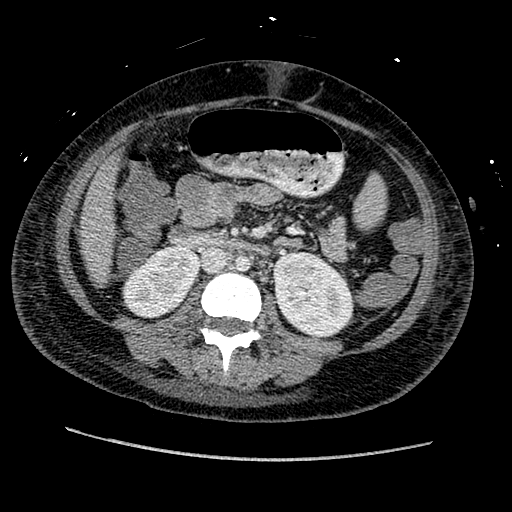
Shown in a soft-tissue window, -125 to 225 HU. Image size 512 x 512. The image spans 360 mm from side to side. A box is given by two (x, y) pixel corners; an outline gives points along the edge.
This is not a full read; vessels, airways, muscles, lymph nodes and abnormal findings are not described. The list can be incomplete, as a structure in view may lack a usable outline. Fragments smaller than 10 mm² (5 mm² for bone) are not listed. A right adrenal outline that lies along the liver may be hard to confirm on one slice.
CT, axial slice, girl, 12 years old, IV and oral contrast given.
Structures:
| Label | Position |
|---|---|
| Liver | outline (120, 149) (122, 152) (113, 188) (114, 240) (111, 270) (109, 279) (102, 288) (90, 279) (86, 271) (78, 242) (78, 226) (82, 205) (92, 177) (106, 157) |
| Spleen | (354, 171)-(388, 229) |
| Stomach | outline (226, 108) (304, 113) (326, 123) (337, 132) (344, 147) (344, 167) (339, 180) (321, 195) (301, 198) (264, 180) (232, 178) (206, 169) (190, 153) (186, 133) (195, 117) |
| Duodenum | outline (178, 226) (198, 228) (214, 232) (241, 240) (247, 244) (263, 244) (267, 246) (269, 250) (247, 251) (229, 247) (196, 249) (188, 245) (174, 243) (169, 239) (170, 231) |
| Small bowel | outline (186, 174) (199, 176) (210, 184) (225, 182) (234, 186) (246, 187) (262, 183) (281, 193) (283, 198) (264, 206) (240, 202) (228, 224) (218, 224) (212, 227) (188, 225) (181, 221) (176, 194) (176, 183); (274, 236)-(302, 247); (318, 216)-(347, 262) |
| Large bowel | outline (133, 152) (140, 152) (156, 174) (168, 183) (175, 197) (176, 213) (165, 226) (154, 251) (124, 279) (114, 282) (112, 275) (116, 248) (122, 233) (123, 209) (120, 194); outline (406, 218) (419, 218) (424, 223) (424, 247) (417, 274) (405, 294) (391, 307) (384, 310) (367, 309) (357, 301) (359, 284) (365, 276) (382, 275) (389, 270) (394, 247) (388, 236) (388, 228) (392, 223) |
| Right kidney | outline (168, 246) (183, 246) (195, 252) (199, 258) (197, 275) (184, 299) (170, 311) (153, 318) (136, 315) (124, 301) (123, 291) (126, 281) (153, 254) |
| Left kidney | outline (292, 252) (317, 256) (346, 283) (351, 295) (352, 311) (348, 322) (337, 332) (328, 336) (306, 334) (291, 324) (281, 311) (275, 292) (274, 267) (281, 256) |
| Bone | (201, 273)-(261, 321); outline (204, 328) (206, 328) (209, 331) (219, 332) (226, 337) (231, 337) (236, 334) (245, 333) (251, 330) (257, 332) (259, 337) (253, 339) (247, 347) (238, 346) (234, 348) (230, 355) (228, 367) (226, 370) (224, 370) (222, 353) (215, 344) (206, 343) (202, 332) |
| Body surface (skin) | outline (230, 60) (276, 60) (300, 64) (330, 74) (369, 94) (394, 112) (422, 141) (465, 210) (473, 251) (473, 284) (463, 323) (435, 367) (412, 389) (386, 405) (348, 417) (295, 423) (232, 423) (166, 413) (98, 389) (58, 367) (34, 346) (22, 328) (12, 296) (12, 252) (26, 207) (53, 162) (86, 127) (134, 92) (179, 72) |